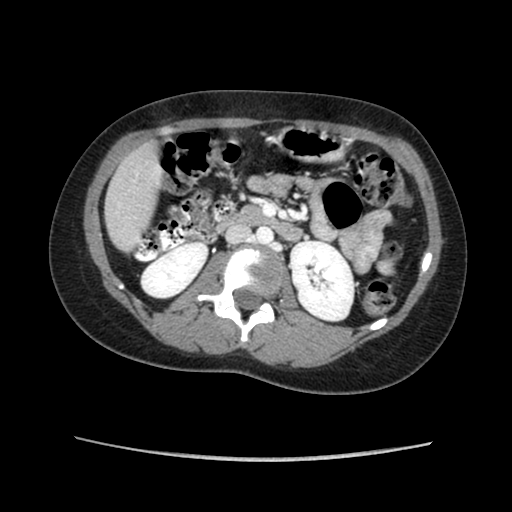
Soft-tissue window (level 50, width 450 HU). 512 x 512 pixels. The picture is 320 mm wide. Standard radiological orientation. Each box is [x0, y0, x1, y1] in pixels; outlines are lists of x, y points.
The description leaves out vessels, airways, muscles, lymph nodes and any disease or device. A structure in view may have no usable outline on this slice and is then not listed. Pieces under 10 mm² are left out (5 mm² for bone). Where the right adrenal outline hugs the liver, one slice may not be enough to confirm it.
Transverse CT slice, female aged 10, with intravenous and oral contrast.
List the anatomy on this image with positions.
Liver: outline 150,139 156,141 158,148 159,181 156,198 142,235 135,246 125,252 115,245 106,226 104,215 106,196 111,178 120,162 136,147
Stomach: [277, 126, 346, 162]
Pancreas: [241, 205, 261, 215]
Duodenum: outline 238,213 247,214 254,217 264,216 274,220 285,222 299,228 302,232 300,237 296,241 287,240 284,239 270,225 266,223 252,225 246,222 234,222 222,231 216,231 216,226 219,223 228,220 234,214
Small bowel: outline 273,174 300,175 311,179 331,178 321,190 320,204 328,224 337,231 352,228 364,215 374,210 390,212 395,220 382,230 378,259 384,263 392,261 395,265 395,275 379,272 375,261 367,271 359,272 337,243 316,237 310,230 311,212 308,205 310,195 295,183 292,183 283,195 261,194 247,186 246,181 252,175 263,177
Large bowel: outline 191,130 206,130 216,137 232,137 241,143 243,155 236,163 227,166 218,163 197,181 201,188 208,187 212,191 214,200 228,198 234,202 235,208 228,217 214,222 213,229 218,237 215,242 209,244 202,239 190,238 151,260 135,259 134,253 142,238 148,236 160,220 168,217 166,206 180,199 163,187 160,164 163,142; outline 370,151 388,155 396,160 403,174 403,184 413,195 413,203 410,207 394,203 382,208 363,200 360,218 344,229 336,229 328,221 322,207 322,192 334,180 345,180 350,184 357,159; [361, 277, 396, 317]; [381, 240, 403, 260]
Right kidney: [141, 242, 207, 298]
Left kidney: outline 303,241 325,242 334,247 346,261 351,271 354,289 349,312 343,319 325,320 313,315 301,305 292,278 291,250
Bone: outline 246,248 257,250 260,254 260,260 257,263 250,264 247,268 249,275 253,278 252,282 235,288 232,291 234,307 240,315 241,322 246,324 250,316 266,303 272,309 273,320 267,323 256,324 248,331 247,339 242,341 241,328 233,320 219,316 215,312 215,304 211,299 199,300 197,298 200,295 214,296 223,290 224,272 230,258 235,252; [370, 319, 386, 329]; [422, 253, 431, 271]
Body surface (skin): outline 203,90 280,90 363,100 400,115 427,141 449,180 459,206 465,230 467,267 461,302 451,329 436,351 411,375 375,391 324,395 295,391 236,373 166,369 107,349 87,335 68,314 52,280 48,243 54,210 73,167 94,140 125,114 156,100